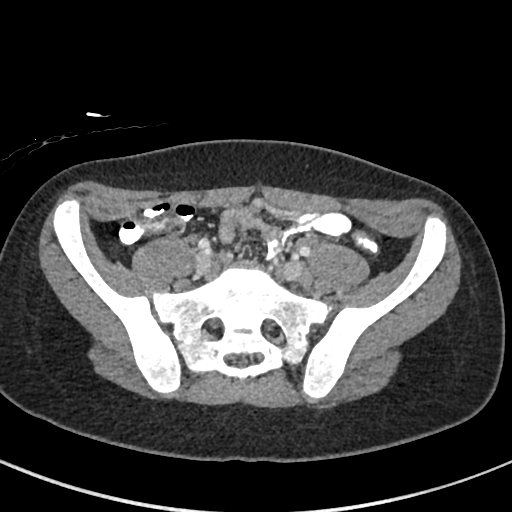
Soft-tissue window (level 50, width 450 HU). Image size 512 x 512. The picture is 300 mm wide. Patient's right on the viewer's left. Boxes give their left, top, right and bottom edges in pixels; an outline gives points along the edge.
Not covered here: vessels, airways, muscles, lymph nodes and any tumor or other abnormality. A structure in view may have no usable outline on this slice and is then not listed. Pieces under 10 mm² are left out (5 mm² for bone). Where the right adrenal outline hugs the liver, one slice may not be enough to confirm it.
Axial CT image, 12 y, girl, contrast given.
Outlined structures:
Small intestine at outline (257, 197) (261, 197) (276, 208) (287, 211) (339, 212) (350, 220) (351, 226) (348, 231) (336, 236) (314, 228) (292, 233) (286, 237) (282, 252) (265, 261) (266, 245) (257, 229) (239, 231) (227, 244) (222, 243) (218, 237) (220, 213) (232, 206) (247, 205). The large intestine is at left=118, top=201, right=197, bottom=245; left=351, top=228, right=381, bottom=257. The bones are at outline (72, 200) (78, 204) (85, 252) (100, 277) (122, 296) (147, 298) (153, 318) (169, 338) (177, 356) (179, 385) (176, 389) (160, 392) (149, 384) (136, 363) (122, 321) (76, 269) (61, 246) (54, 228) (54, 214) (59, 205); outline (229, 268) (260, 270) (290, 293) (314, 299) (330, 308) (322, 322) (309, 325) (305, 350) (297, 351) (301, 357) (298, 361) (282, 357) (279, 367) (242, 378) (216, 369) (197, 371) (189, 367) (183, 349) (179, 347) (183, 341) (174, 335) (175, 325) (171, 321) (160, 319) (153, 295) (194, 290) with a hole (215, 316) (224, 323) (223, 337) (216, 342) (205, 340) (200, 343) (197, 340) (199, 327) (205, 319) with a hole (266, 317) (274, 319) (289, 337) (290, 345) (283, 354) (260, 333) (259, 327) with a hole (241, 351) (261, 352) (264, 360) (241, 369) (224, 363) (225, 354); outline (429, 218) (437, 218) (445, 226) (444, 252) (437, 265) (414, 291) (359, 335) (341, 375) (330, 390) (321, 397) (310, 396) (303, 386) (308, 359) (314, 347) (344, 308) (362, 308) (376, 304) (403, 282) (415, 263). The skin surface is at outline (235, 138) (300, 142) (344, 152) (428, 182) (450, 195) (467, 212) (491, 254) (505, 314) (505, 349) (499, 380) (490, 399) (475, 415) (450, 429) (410, 443) (338, 459) (301, 463) (192, 461) (123, 449) (76, 435) (25, 412) (1, 397) (1, 241) (31, 196) (54, 175) (82, 162) (190, 142).